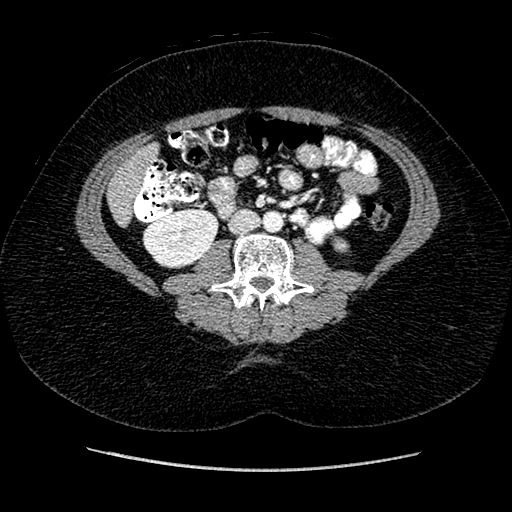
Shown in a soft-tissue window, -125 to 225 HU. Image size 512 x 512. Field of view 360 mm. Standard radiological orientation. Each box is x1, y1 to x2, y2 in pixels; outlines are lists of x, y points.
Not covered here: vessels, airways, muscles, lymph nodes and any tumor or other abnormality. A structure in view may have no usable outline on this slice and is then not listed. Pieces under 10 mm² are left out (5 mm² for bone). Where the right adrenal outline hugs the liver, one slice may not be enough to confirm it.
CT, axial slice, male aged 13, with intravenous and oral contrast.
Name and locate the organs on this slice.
The liver is at outline [154, 141, 159, 144, 157, 155, 148, 164, 145, 170, 139, 189, 133, 199, 132, 213, 129, 222, 124, 227, 120, 226, 114, 219, 108, 205, 108, 183, 116, 170, 133, 153]. Small bowel: outline [221, 175, 230, 176, 237, 185, 235, 196, 237, 208, 224, 221, 218, 217, 216, 209, 210, 203, 206, 195, 207, 185, 210, 180]; outline [243, 154, 251, 154, 256, 156, 259, 160, 259, 164, 257, 169, 253, 173, 244, 177, 239, 177, 234, 174, 232, 167, 235, 159]; outline [282, 169, 295, 171, 303, 178, 303, 184, 300, 189, 296, 191, 289, 191, 284, 189, 278, 183, 277, 176, 279, 171]; outline [329, 134, 352, 140, 361, 149, 369, 150, 377, 162, 380, 183, 374, 193, 357, 195, 361, 206, 361, 214, 358, 217, 343, 230, 336, 230, 323, 244, 317, 245, 308, 240, 304, 229, 290, 221, 288, 215, 295, 208, 303, 208, 311, 218, 325, 215, 332, 219, 341, 205, 342, 189, 336, 180, 347, 168, 332, 165, 306, 168, 296, 157, 300, 147, 305, 144, 319, 146]. The large bowel is at outline [156, 159, 171, 162, 181, 170, 199, 173, 205, 184, 194, 200, 185, 201, 172, 211, 149, 222, 144, 222, 139, 220, 134, 213, 134, 201, 140, 191, 148, 167]; outline [218, 122, 223, 124, 228, 131, 228, 143, 224, 147, 210, 146, 208, 149, 209, 159, 207, 163, 202, 166, 188, 165, 182, 159, 181, 150, 173, 147, 168, 142, 167, 138, 171, 132, 179, 130, 201, 130]; outline [250, 114, 314, 124, 323, 128, 325, 133, 324, 138, 319, 143, 307, 142, 294, 150, 281, 147, 276, 153, 268, 154, 254, 149, 251, 145, 250, 138, 244, 129, 244, 120]; outline [384, 200, 388, 200, 393, 204, 394, 211, 389, 218, 387, 227, 383, 231, 378, 231, 374, 229, 370, 224, 364, 213, 364, 208, 369, 203, 378, 203]. The right kidney is at outline [187, 209, 204, 210, 216, 218, 218, 226, 213, 241, 201, 256, 185, 266, 162, 265, 146, 249, 143, 242, 143, 232, 149, 224, 158, 218]. Left kidney at outline [333, 236, 339, 236, 348, 244, 348, 250, 346, 252, 341, 253, 333, 247]. Bone at outline [257, 234, 276, 236, 285, 242, 292, 260, 290, 276, 294, 281, 311, 286, 312, 291, 296, 293, 286, 303, 282, 301, 277, 303, 274, 294, 268, 294, 263, 301, 263, 307, 260, 308, 259, 296, 255, 293, 250, 294, 252, 300, 248, 304, 238, 307, 226, 291, 212, 289, 212, 286, 228, 282, 234, 277, 237, 240, 243, 236] with a hole [254, 276, 272, 277, 274, 284, 264, 293, 260, 293, 249, 283]. Body surface (skin): outline [250, 38, 322, 44, 362, 58, 382, 70, 414, 95, 451, 136, 488, 183, 509, 218, 510, 294, 499, 332, 478, 380, 449, 405, 405, 423, 375, 429, 319, 429, 278, 415, 264, 414, 209, 433, 148, 433, 110, 423, 64, 401, 23, 360, 1, 294, 1, 240, 64, 134, 107, 85, 131, 68, 168, 52].